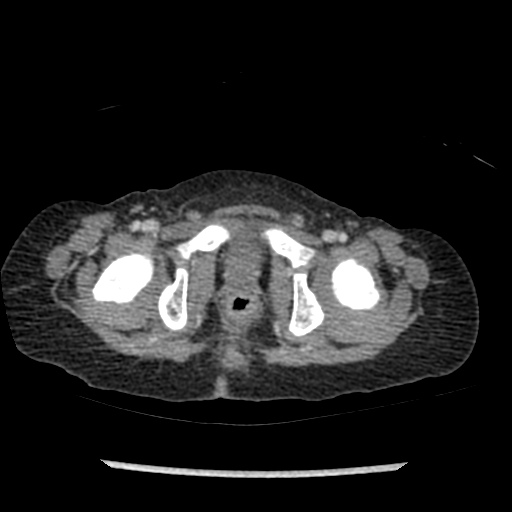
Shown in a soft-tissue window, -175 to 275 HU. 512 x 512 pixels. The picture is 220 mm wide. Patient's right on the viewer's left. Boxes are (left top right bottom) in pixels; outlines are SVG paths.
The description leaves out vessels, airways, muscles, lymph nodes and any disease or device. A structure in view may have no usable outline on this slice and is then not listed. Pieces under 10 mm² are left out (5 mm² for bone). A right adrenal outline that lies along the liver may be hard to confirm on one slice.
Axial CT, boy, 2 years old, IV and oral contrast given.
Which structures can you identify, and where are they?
Urinary bladder: (227 234 260 262); 1.5 cm². The rectum is at (222 292 261 327); 2.1 cm². Prostate at (225 264 259 287); 1.3 cm². Right proximal femur at (91 252 155 304); 4.5 cm². The left femoral head is at (335 259 379 310); 3.3 cm². The other bones are at (158 268 187 329); outline M210 225L221 226L227 231L228 237L212 250L206 251L196 249L192 251L187 258L183 257L178 248L181 245L186 244L203 229Z; outline M271 229L281 230L299 244L313 252L304 265L293 267L292 262L289 258L277 253L274 250L265 233Z; (289 273 324 336); (332 277 336 289). The skin surface is at outline M223 169L280 176L361 214L399 226L426 230L444 239L463 260L477 297V334L465 360L454 370L438 377L325 400L182 402L99 389L34 359L21 349L1 303V258L38 213L67 200L106 201Z.